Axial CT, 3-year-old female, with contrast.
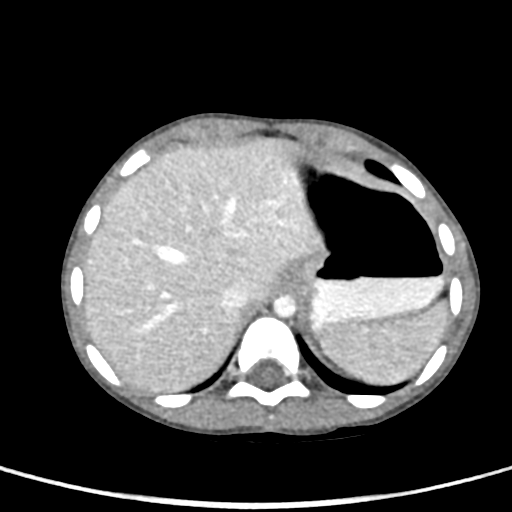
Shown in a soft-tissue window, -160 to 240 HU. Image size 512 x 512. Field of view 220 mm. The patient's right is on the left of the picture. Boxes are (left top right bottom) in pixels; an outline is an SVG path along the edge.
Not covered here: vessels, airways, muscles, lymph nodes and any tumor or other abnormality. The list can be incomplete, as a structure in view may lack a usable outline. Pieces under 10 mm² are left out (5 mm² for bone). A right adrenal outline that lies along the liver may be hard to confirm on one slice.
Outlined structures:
| Structure | Location |
|---|---|
| Liver | outline M264 138H282L297 146L294 173L315 236V248L302 262L283 266L276 272L271 294L247 308L237 339L215 372L195 385L175 392L147 391L125 384L92 340L85 313L86 257L107 204L132 175L170 150L237 144Z |
| Spinal canal | (250 357 285 390) |
| Esophagus | (276 267 302 293) |
| Stomach | outline M304 161L343 168L374 184L399 190L417 203L435 230L446 267L443 289L430 304L402 316L340 325L319 335L313 332L306 314L303 269L316 251L318 240L296 173L297 166Z |
| Left lung | outline M303 346L326 370L332 374L347 382L363 386L373 391L368 393H352L348 391H343L331 385L321 376L317 369L307 359L303 351Z; (369 164 390 177) |
| Spleen | outline M443 299L447 301V318L439 343L425 363L401 381L377 384L363 380L332 361L322 349L321 339L329 332L414 316Z |
| Bones | (70 270 83 300); (84 208 99 231); (87 347 116 382); (122 151 147 174); (158 394 188 407); outline M294 381L298 382L304 387L305 393L303 395L286 396L272 405L262 403L248 395H234L232 393V389L241 382L250 384L261 390L270 392Z; (238 318 298 372); (351 396 381 407); (394 166 423 196); (420 348 444 381); (438 226 453 252); (450 281 461 311) |
| Skin surface | outline M208 112L273 119L311 118L350 126L384 142L406 158L443 199L473 253L479 278V305L457 360L441 382L422 399L377 423L319 435H204L175 429L137 413L107 393L84 368L68 334L60 293L64 254L76 219L100 179L137 140L180 118Z |